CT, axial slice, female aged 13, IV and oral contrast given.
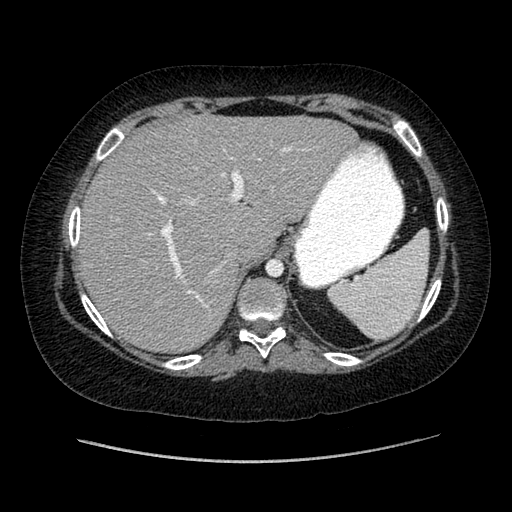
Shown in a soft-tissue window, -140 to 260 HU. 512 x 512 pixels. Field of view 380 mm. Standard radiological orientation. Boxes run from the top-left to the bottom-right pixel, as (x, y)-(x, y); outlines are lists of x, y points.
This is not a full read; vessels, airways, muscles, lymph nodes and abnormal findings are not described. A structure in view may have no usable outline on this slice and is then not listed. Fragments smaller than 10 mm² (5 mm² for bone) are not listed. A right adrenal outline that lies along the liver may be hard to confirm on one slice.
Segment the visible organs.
| Structure | Location |
|---|---|
| Liver | outline (180, 115) (316, 116) (345, 124) (356, 134) (352, 145) (323, 178) (303, 216) (288, 225) (268, 247) (242, 266) (231, 305) (216, 333) (189, 351) (158, 352) (123, 339) (98, 311) (84, 284) (79, 241) (86, 197) (105, 159) (142, 126) (160, 118); area 235.8 cm² |
| Vertebral canal | (253, 317)-(270, 334) |
| Stomach | outline (364, 142) (376, 144) (387, 159) (403, 196) (401, 220) (386, 249) (371, 262) (325, 288) (306, 287) (300, 282) (295, 260) (296, 242) (320, 189) (337, 163); area 57.1 cm² |
| Spleen | outline (422, 228) (427, 228) (429, 245) (427, 274) (419, 304) (398, 333) (382, 339) (371, 338) (334, 305) (328, 297) (328, 290) (335, 284) (359, 278) (375, 263) (408, 243); area 33.9 cm² |
| Bone | (68, 207)-(80, 245); outline (84, 295) (102, 317) (110, 335) (104, 332) (86, 311) (82, 302) (82, 296); outline (115, 128) (122, 133) (122, 139) (107, 155) (101, 159) (98, 159) (97, 154) (98, 149) (100, 147) (100, 143); (165, 355)-(200, 369); outline (279, 327) (285, 332) (285, 335) (271, 346) (265, 357) (260, 353) (260, 351) (254, 343) (247, 340) (241, 340) (239, 337) (240, 331) (245, 330) (262, 339) (266, 338); (243, 311)-(279, 319); (324, 352)-(359, 366); outline (399, 121) (404, 122) (417, 139) (420, 148) (419, 155) (416, 155) (411, 150) (395, 129) (394, 126); outline (437, 280) (439, 280) (440, 282) (437, 295) (427, 312) (423, 317) (418, 320) (425, 299) (434, 282); (436, 199)-(447, 230) |
| Body surface (skin) | outline (199, 64) (361, 66) (399, 81) (436, 115) (459, 149) (479, 190) (487, 220) (491, 256) (487, 300) (477, 329) (458, 359) (441, 375) (414, 391) (341, 413) (293, 421) (230, 423) (106, 407) (79, 395) (52, 372) (30, 329) (20, 275) (24, 223) (36, 185) (69, 132) (111, 90) (151, 70) |